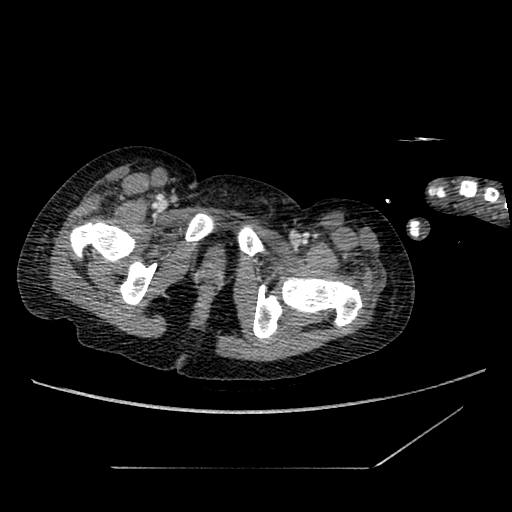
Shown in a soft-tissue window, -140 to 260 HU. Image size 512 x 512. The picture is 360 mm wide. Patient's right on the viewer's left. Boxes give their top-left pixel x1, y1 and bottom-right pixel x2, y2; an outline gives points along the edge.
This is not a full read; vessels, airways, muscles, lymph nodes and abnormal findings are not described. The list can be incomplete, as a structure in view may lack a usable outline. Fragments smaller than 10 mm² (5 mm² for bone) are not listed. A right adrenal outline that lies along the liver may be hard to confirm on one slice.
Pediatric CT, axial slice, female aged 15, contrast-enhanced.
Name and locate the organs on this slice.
Bladder: x1=202 y1=247 x2=226 y2=273; area 2.6 cm². Rectum: x1=198 y1=284 x2=214 y2=307; area 1.5 cm². Upper right femur: x1=71 y1=223 x2=134 y2=260; area 8.1 cm². Upper left femur: x1=282 y1=277 x2=361 y2=325; area 11.9 cm². Remaining bones: x1=120 y1=262 x2=156 y2=304; x1=185 y1=214 x2=212 y2=241; x1=238 y1=227 x2=262 y2=256; x1=253 y1=285 x2=281 y2=338; x1=411 y1=222 x2=418 y2=235; x1=434 y1=188 x2=444 y2=197; x1=460 y1=181 x2=476 y2=197; x1=484 y1=188 x2=498 y2=201. The body surface (skin) is at outline [130, 146, 156, 148, 172, 154, 203, 177, 233, 175, 264, 182, 305, 207, 321, 200, 339, 198, 375, 208, 398, 231, 411, 265, 414, 296, 405, 326, 394, 339, 370, 355, 302, 377, 263, 382, 209, 381, 151, 369, 119, 355, 91, 349, 80, 342, 67, 324, 35, 315, 24, 304, 16, 277, 20, 252, 34, 220, 54, 193, 80, 168, 102, 154]; x1=405 y1=216 x2=431 y2=241; outline [448, 176, 473, 176, 495, 182, 503, 193, 509, 213, 508, 221, 503, 224, 495, 224, 476, 217, 444, 213, 432, 208, 426, 199, 426, 190, 434, 180].